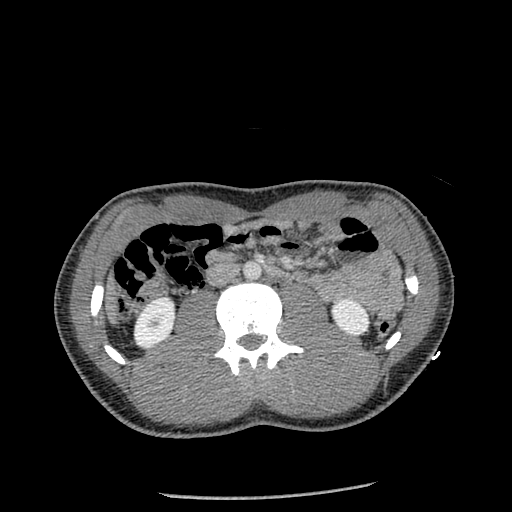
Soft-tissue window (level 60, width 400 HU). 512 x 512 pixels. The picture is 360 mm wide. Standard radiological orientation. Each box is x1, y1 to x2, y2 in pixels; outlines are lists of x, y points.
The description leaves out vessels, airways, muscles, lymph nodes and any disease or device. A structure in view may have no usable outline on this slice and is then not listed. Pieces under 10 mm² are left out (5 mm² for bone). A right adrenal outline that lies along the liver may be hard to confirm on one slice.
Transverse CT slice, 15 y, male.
Outlined structures:
Liver: x1=105 y1=268 x2=117 y2=324. Large intestine at outline [133, 238, 141, 240, 162, 253, 169, 291, 167, 294, 154, 297, 146, 302, 134, 318, 121, 321, 118, 316, 113, 268, 118, 256]; x1=335 y1=216 x2=379 y2=256; x1=374 y1=317 x2=395 y2=341. Right kidney at x1=133 y1=297 x2=174 y2=349. Small intestine: outline [320, 214, 333, 215, 338, 234, 331, 242, 321, 245, 314, 255, 298, 258, 279, 255, 261, 247, 238, 251, 221, 248, 205, 273, 208, 286, 196, 292, 181, 292, 174, 288, 164, 252, 139, 236, 148, 226, 165, 222, 235, 223, 299, 219]; outline [383, 246, 393, 253, 402, 275, 403, 304, 394, 316, 373, 314, 361, 301, 353, 297, 337, 297, 329, 303, 324, 303, 311, 287, 289, 278, 291, 273, 298, 270, 313, 274, 331, 272, 345, 261, 372, 256]. Duodenum: x1=219 y1=252 x2=239 y2=261; x1=265 y1=264 x2=283 y2=276. Spinal canal: x1=239 y1=334 x2=263 y2=349. Left kidney at x1=331 y1=299 x2=369 y2=335. The bones are at x1=91 y1=286 x2=103 y2=314; x1=106 y1=346 x2=123 y2=363; outline [250, 283, 264, 284, 276, 293, 281, 302, 280, 321, 275, 329, 277, 336, 282, 342, 302, 350, 288, 352, 271, 368, 268, 367, 268, 357, 265, 353, 257, 358, 254, 367, 247, 358, 241, 357, 238, 362, 239, 370, 235, 374, 228, 362, 217, 355, 224, 344, 225, 334, 217, 319, 216, 307, 225, 290, 231, 286] with a hole [249, 331, 266, 336, 266, 340, 255, 350, 247, 350, 236, 342]; x1=386 y1=333 x2=399 y2=348; x1=406 y1=276 x2=417 y2=293. Skin surface: outline [299, 180, 381, 184, 405, 196, 424, 215, 443, 245, 453, 274, 451, 316, 434, 358, 389, 406, 369, 419, 340, 429, 301, 431, 256, 425, 224, 435, 174, 438, 148, 435, 122, 423, 87, 388, 70, 361, 56, 326, 56, 282, 64, 260, 82, 229, 109, 200, 134, 188, 175, 182, 260, 188].